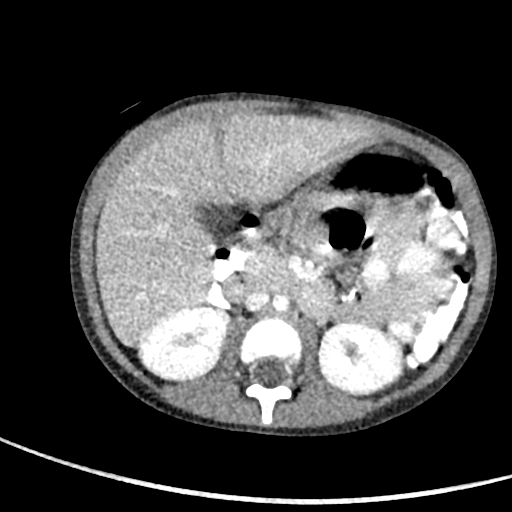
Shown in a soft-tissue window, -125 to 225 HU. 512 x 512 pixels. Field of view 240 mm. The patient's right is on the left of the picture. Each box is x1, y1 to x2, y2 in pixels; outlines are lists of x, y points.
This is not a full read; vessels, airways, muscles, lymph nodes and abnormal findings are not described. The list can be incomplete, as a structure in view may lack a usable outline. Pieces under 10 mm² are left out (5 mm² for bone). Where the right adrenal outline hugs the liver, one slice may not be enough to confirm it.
Pediatric CT, axial slice, 4-year-old girl, with contrast.
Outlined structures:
- Liver: outline [260, 114, 336, 122, 366, 130, 381, 139, 345, 155, 272, 201, 232, 203, 211, 197, 196, 199, 191, 205, 191, 215, 199, 230, 213, 243, 213, 276, 209, 292, 197, 304, 164, 314, 145, 330, 135, 347, 127, 346, 110, 326, 97, 276, 97, 231, 110, 188, 135, 155, 166, 132, 207, 120]; area 64.4 cm²
- Right kidney: outline [192, 307, 216, 308, 229, 315, 229, 325, 219, 358, 206, 373, 198, 377, 183, 380, 162, 378, 142, 361, 142, 339, 164, 316]; area 11.2 cm²
- Gallbladder: outline [206, 199, 227, 204, 235, 212, 238, 227, 237, 233, 232, 239, 214, 239, 207, 235, 197, 224, 193, 213, 194, 204, 199, 200]; area 3.2 cm²
- Large bowel: outline [247, 210, 255, 210, 258, 212, 261, 219, 261, 226, 257, 232, 248, 235, 244, 239, 244, 243, 249, 250, 244, 257, 243, 268, 228, 274, 221, 283, 221, 292, 229, 307, 225, 308, 209, 305, 205, 303, 205, 301, 210, 294, 215, 277, 215, 246, 217, 244, 230, 243, 236, 239, 240, 230, 240, 217]; outline [457, 262, 466, 266, 472, 275, 471, 283, 459, 314, 448, 335, 431, 358, 417, 367, 410, 367, 406, 362, 406, 355, 412, 346, 422, 317, 449, 292, 452, 286, 450, 268]; outline [425, 163, 431, 163, 442, 170, 448, 176, 452, 184, 469, 232, 466, 250, 462, 255, 455, 254, 455, 250, 461, 239, 461, 234, 454, 222, 448, 217, 441, 217, 426, 223, 425, 210, 416, 199, 423, 191, 428, 180, 423, 167]; area 14.9 cm²
- Duodenum: outline [234, 273, 249, 274, 268, 285, 297, 280, 318, 282, 334, 295, 336, 299, 335, 309, 329, 318, 323, 321, 316, 321, 308, 316, 292, 299, 280, 293, 265, 290, 252, 292, 239, 304, 231, 303, 224, 296, 222, 286, 225, 280]; outline [284, 205, 287, 206, 292, 212, 293, 216, 291, 220, 265, 239, 254, 244, 250, 244, 248, 242, 248, 238, 258, 234, 262, 230, 265, 215, 271, 210]; area 7.4 cm²
- Pancreas: outline [264, 245, 274, 247, 283, 255, 287, 262, 287, 267, 296, 276, 294, 278, 269, 283, 246, 270, 245, 262, 247, 256, 257, 247]; area 2.9 cm²
- Vertebral canal: outline [264, 360, 275, 360, 281, 363, 285, 368, 285, 379, 280, 385, 268, 388, 259, 384, 256, 380, 256, 366]
- Small bowel: outline [298, 192, 308, 200, 335, 196, 377, 201, 408, 200, 421, 207, 426, 226, 447, 219, 456, 227, 459, 238, 448, 269, 449, 289, 421, 314, 409, 344, 402, 344, 377, 325, 332, 319, 338, 308, 341, 285, 314, 261, 289, 249, 280, 238, 280, 232, 294, 219, 295, 213, 290, 204]; area 36.9 cm²
- Stomach: outline [372, 153, 400, 154, 415, 161, 422, 168, 426, 178, 421, 190, 414, 196, 397, 199, 343, 194, 308, 198, 304, 195, 313, 181, 336, 165, 350, 158]; area 9.3 cm²
- Left kidney: outline [344, 323, 371, 326, 398, 344, 403, 364, 397, 377, 387, 386, 370, 394, 351, 394, 336, 389, 324, 378, 318, 364, 322, 338, 328, 330]; area 10.7 cm²
- Bone: outline [276, 319, 282, 320, 291, 326, 297, 333, 300, 345, 299, 356, 297, 358, 292, 355, 280, 357, 270, 354, 255, 357, 250, 361, 245, 361, 242, 358, 242, 346, 247, 333, 256, 324]; outline [253, 384, 258, 384, 264, 388, 275, 388, 278, 386, 285, 386, 289, 389, 291, 393, 289, 397, 280, 398, 274, 402, 271, 411, 271, 420, 268, 423, 265, 423, 262, 420, 262, 407, 259, 400, 254, 396, 248, 395, 246, 392, 246, 390]
- Body surface (skin): outline [226, 89, 292, 94, 389, 114, 439, 137, 463, 158, 471, 170, 491, 221, 496, 245, 496, 279, 491, 307, 483, 329, 460, 369, 439, 391, 411, 411, 368, 429, 316, 440, 211, 428, 162, 413, 137, 398, 108, 371, 91, 347, 76, 312, 70, 278, 73, 219, 90, 172, 113, 141, 140, 118, 182, 97]